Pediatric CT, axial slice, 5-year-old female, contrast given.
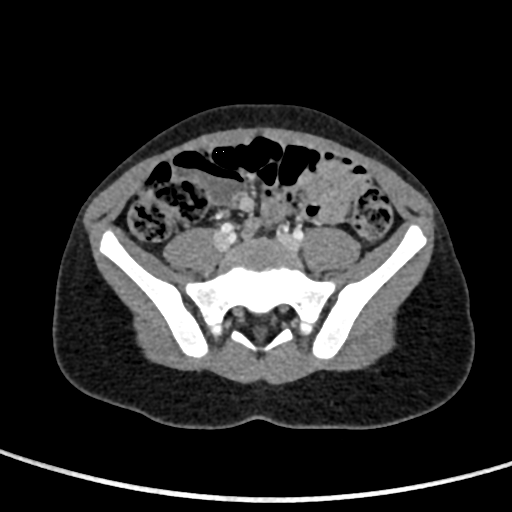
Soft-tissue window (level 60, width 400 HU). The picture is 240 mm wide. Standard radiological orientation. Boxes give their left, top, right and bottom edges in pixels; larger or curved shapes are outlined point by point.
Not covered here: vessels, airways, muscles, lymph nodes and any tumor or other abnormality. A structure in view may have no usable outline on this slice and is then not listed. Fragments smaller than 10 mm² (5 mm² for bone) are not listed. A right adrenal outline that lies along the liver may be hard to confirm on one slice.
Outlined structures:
[{"structure": "large bowel", "location": ["outline (162, 160) (170, 163) (174, 178) (191, 176) (201, 182) (209, 192) (210, 202) (199, 223) (181, 229) (165, 241) (150, 243) (132, 234) (127, 226) (126, 217) (144, 176)", "outline (291, 190) (295, 190) (297, 192) (299, 200) (299, 212) (296, 216) (285, 219) (270, 227) (261, 225) (250, 237) (240, 237) (242, 224) (246, 218) (256, 216) (262, 205)", "left=351, top=186, right=393, bottom=241"]},
{"structure": "small bowel", "location": ["outline (261, 134) (346, 156) (363, 164) (373, 183) (358, 191) (346, 220) (324, 224) (303, 217) (296, 187) (261, 202) (259, 183) (251, 176) (248, 195) (253, 209) (245, 212) (231, 207) (213, 207) (212, 192) (199, 177) (190, 173) (174, 174) (171, 158) (181, 150) (242, 142)"]},
{"structure": "bone", "location": ["outline (107, 231) (115, 236) (138, 265) (154, 277) (172, 285) (179, 292) (183, 306) (198, 325) (207, 346) (207, 351) (203, 355) (195, 357) (183, 351) (153, 301) (115, 262) (100, 251) (102, 237)", "outline (235, 267) (255, 272) (282, 267) (298, 270) (313, 281) (331, 282) (334, 288) (317, 318) (310, 324) (308, 332) (302, 330) (302, 320) (295, 308) (288, 303) (279, 303) (263, 312) (253, 311) (244, 305) (232, 306) (224, 313) (219, 323) (220, 330) (215, 333) (199, 306) (187, 293) (186, 286) (189, 283) (212, 280)", "left=231, top=331, right=255, bottom=349", "left=265, top=329, right=292, bottom=349", "outline (412, 225) (421, 230) (426, 239) (425, 243) (364, 304) (338, 350) (328, 358) (317, 357) (313, 352) (314, 342) (340, 292) (348, 284) (362, 280) (383, 264) (395, 251)"]},
{"structure": "body surface (skin)", "location": ["outline (231, 104) (290, 104) (328, 114) (390, 153) (428, 191) (447, 226) (465, 277) (475, 339) (469, 373) (456, 393) (442, 405) (409, 421) (366, 430) (298, 430) (266, 422) (250, 422) (226, 429) (194, 430) (163, 425) (95, 399) (65, 377) (57, 363) (52, 342) (54, 296) (60, 261) (82, 205) (114, 168) (151, 138) (196, 113)"]}]